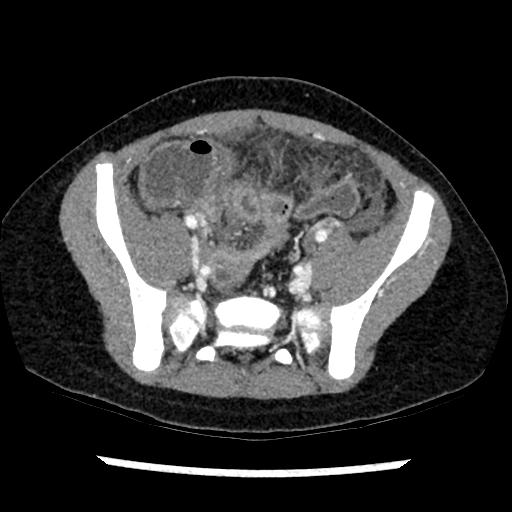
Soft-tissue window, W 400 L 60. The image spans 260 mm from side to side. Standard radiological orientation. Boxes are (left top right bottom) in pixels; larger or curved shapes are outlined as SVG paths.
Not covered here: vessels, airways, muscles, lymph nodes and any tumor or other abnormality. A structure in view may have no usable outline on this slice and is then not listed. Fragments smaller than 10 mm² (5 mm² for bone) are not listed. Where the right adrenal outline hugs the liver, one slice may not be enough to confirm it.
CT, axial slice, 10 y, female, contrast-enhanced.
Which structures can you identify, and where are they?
Large intestine: outline M197 137L219 141L234 157V173L224 193L205 205L181 202L158 210L148 209L142 202L138 186L139 171L148 153L163 142Z; outline M344 176L353 178L358 187V205L352 216L343 217L333 211H327L305 221L296 219L295 212L299 206L316 193Z
Small intestine: outline M237 180L274 190L290 198L289 238L268 252L241 288L223 294L212 285V266L199 262L200 241L213 248L225 244L242 251L258 244L264 237L266 227L261 221L244 219L238 229L221 232L210 228L195 209L220 200Z
Skeleton: outline M99 163L112 165V182L121 233L136 273L148 285L166 294V305L161 313L163 350L158 366L150 371L139 369L133 362L135 327L127 278L97 225L96 165Z; (170 299 206 350); (196 346 215 360); outline M239 297L259 298L273 304L279 310V315L273 325L269 340L266 343L253 346L215 345L217 340L215 323L219 318L215 310L221 302Z; (275 349 291 363); (292 310 319 352); outline M418 190L428 193L434 200L425 239L420 247L394 269L379 286L359 329L353 371L348 377L337 379L328 371L332 339L331 310L333 307L357 299L382 274L401 239L409 219L414 194Z
Outer skin contour: outline M221 76L289 77L328 88L376 116L442 172L492 246L509 287L508 302L489 358L470 384L439 399L377 419L309 431L248 434L195 430L161 423L66 391L31 371L20 353L1 300V217L36 178L93 133L161 94L192 82Z